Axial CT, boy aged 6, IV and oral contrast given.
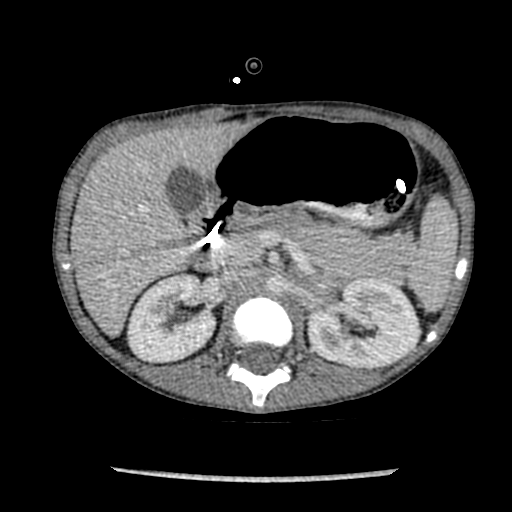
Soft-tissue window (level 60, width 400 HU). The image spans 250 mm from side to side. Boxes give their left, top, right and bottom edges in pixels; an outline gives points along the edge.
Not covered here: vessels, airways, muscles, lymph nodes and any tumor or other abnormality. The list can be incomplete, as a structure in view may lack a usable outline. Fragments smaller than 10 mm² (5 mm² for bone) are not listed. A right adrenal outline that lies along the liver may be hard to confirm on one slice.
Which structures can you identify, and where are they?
Liver: outline (248, 119) (250, 123) (220, 149) (208, 174) (182, 161) (167, 168) (162, 180) (163, 193) (174, 215) (189, 230) (185, 265) (147, 284) (132, 302) (120, 332) (115, 336) (105, 333) (80, 296) (71, 258) (74, 211) (80, 186) (91, 164) (107, 149) (141, 135)
Right kidney: outline (180, 274) (191, 275) (199, 281) (205, 304) (214, 319) (213, 331) (203, 345) (179, 359) (166, 362) (142, 360) (128, 344) (128, 328) (134, 309) (151, 287)
Gallbladder: left=166, top=164, right=205, bottom=214
Duodenum: left=189, top=232, right=219, bottom=271
Stomach: outline (279, 113) (371, 120) (404, 131) (411, 139) (420, 163) (419, 183) (404, 212) (393, 223) (376, 227) (357, 224) (312, 208) (288, 208) (246, 218) (229, 240) (193, 223) (192, 218) (207, 200) (214, 167) (224, 149) (260, 119)
Pancreas: left=225, top=239, right=259, bottom=264; outline (290, 213) (306, 214) (377, 238) (388, 238) (405, 232) (412, 234) (417, 242) (417, 249) (406, 277) (397, 280) (383, 272) (348, 276) (300, 248) (289, 235) (256, 225)
Spinal canal: left=241, top=343, right=279, bottom=374
Left kidney: outline (366, 277) (383, 278) (405, 295) (416, 317) (418, 342) (399, 359) (371, 367) (343, 365) (316, 354) (308, 336) (311, 316) (339, 299) (350, 282)
Spleen: outline (434, 193) (442, 196) (454, 210) (458, 221) (458, 239) (447, 298) (439, 311) (429, 313) (416, 298) (409, 277) (420, 249) (420, 224) (424, 207)
Bones: left=62, top=262, right=70, bottom=269; outline (233, 364) (237, 364) (239, 367) (247, 370) (254, 375) (260, 376) (267, 376) (278, 368) (283, 369) (284, 367) (287, 367) (289, 370) (288, 375) (290, 377) (287, 381) (278, 383) (273, 387) (265, 395) (263, 404) (261, 406) (258, 406) (252, 402) (253, 396) (250, 389) (242, 382) (233, 380) (231, 376) (228, 375) (228, 372); left=234, top=298, right=291, bottom=345; left=428, top=333, right=435, bottom=341; left=455, top=259, right=466, bottom=278
Skin surface: outline (318, 100) (353, 102) (418, 120) (432, 128) (459, 161) (475, 208) (473, 263) (459, 310) (441, 342) (408, 373) (370, 395) (324, 407) (265, 415) (177, 401) (137, 383) (111, 365) (76, 328) (62, 298) (52, 259) (52, 230) (58, 193) (66, 171) (80, 149) (103, 126) (132, 114) (208, 102) (282, 105)